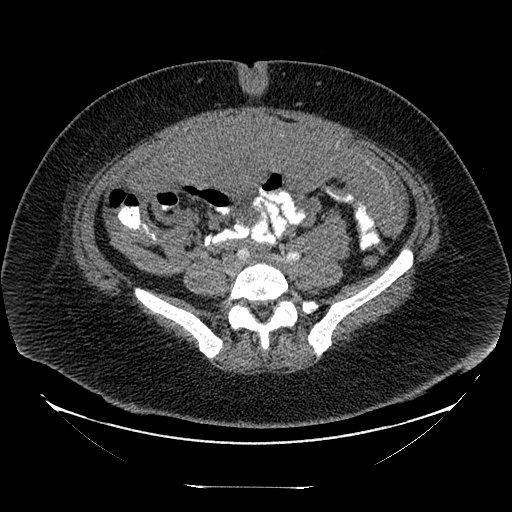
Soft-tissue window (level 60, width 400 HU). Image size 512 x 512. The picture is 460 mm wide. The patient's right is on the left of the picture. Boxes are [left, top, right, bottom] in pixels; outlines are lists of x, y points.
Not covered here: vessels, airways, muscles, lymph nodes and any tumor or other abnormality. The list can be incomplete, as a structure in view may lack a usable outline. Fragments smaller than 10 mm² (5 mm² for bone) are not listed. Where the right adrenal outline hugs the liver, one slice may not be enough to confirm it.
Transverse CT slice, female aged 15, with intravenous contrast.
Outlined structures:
[{"structure": "large bowel", "location": ["outline 112,187 121,187 131,190 138,196 142,220 153,231 155,239 150,239 145,236 131,236 125,233 119,227 106,202 107,191", "outline 324,185 331,185 347,190 359,197 364,202 381,234 383,240 381,247 373,247 366,250 360,249 354,208 351,204 341,203 333,199 321,188"], "area": "area 23.3 cm²"},
{"structure": "small bowel", "location": ["outline 184,183 193,184 199,187 214,187 225,192 230,197 232,202 229,214 224,216 219,215 211,206 189,197 183,192 180,194 176,205 172,209 161,209 155,197 155,192 169,189 176,190", "outline 271,171 280,172 283,175 284,189 291,194 296,207 299,210 308,210 307,218 298,228 291,235 272,245 256,242 248,236 205,244 203,239 211,231 219,232 227,226 231,227 235,222 244,226 252,226 258,221 261,211 252,202 258,193 256,184"], "area": "area 37.3 cm²"},
{"structure": "bladder", "location": ["[234, 202, 258, 224]"], "area": "area 3.4 cm²"},
{"structure": "bone", "location": ["outline 137,289 143,290 177,308 191,313 217,338 221,340 222,347 214,356 209,357 206,355 201,351 198,340 187,329 173,319 161,313 155,312 146,306 137,297", "outline 283,301 288,301 293,304 297,313 296,320 292,325 281,325 269,331 267,348 264,348 262,346 260,334 258,331 246,327 234,328 228,319 228,313 231,308 237,305 245,307 259,324 264,325 271,319 275,310", "[231, 264, 288, 300]", "[303, 302, 317, 312]", "outline 404,250 408,250 412,254 411,266 378,294 344,316 332,331 330,337 331,344 320,354 317,354 308,339 315,325 324,318 333,304 352,297 372,284 391,266"]},
{"structure": "body surface (skin)", "location": ["outline 200,60 245,63 295,60 342,68 397,92 441,130 474,180 494,222 511,270 510,292 500,331 495,345 482,361 393,407 323,425 247,429 199,425 128,412 85,391 20,352 2,297 0,266 17,206 41,159 67,124 106,92 149,72"]}]